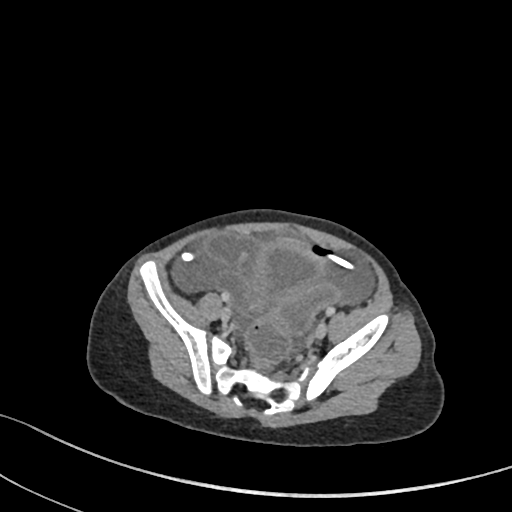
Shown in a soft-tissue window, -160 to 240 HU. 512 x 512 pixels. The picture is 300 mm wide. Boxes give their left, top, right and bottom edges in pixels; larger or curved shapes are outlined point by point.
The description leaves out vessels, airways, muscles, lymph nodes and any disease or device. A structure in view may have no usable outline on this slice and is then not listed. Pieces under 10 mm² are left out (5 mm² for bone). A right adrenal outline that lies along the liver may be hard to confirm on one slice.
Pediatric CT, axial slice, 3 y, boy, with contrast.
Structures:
- Small intestine: outline (286, 227) (303, 232) (316, 244) (361, 254) (375, 275) (370, 296) (359, 303) (342, 305) (342, 288) (334, 281) (323, 279) (326, 269) (319, 258) (305, 246) (280, 238) (267, 239) (260, 247) (254, 276) (256, 310) (237, 335) (232, 329) (231, 299) (227, 290) (186, 293) (172, 280) (170, 268) (177, 256) (208, 232) (261, 233)
- Large intestine: outline (321, 281) (330, 282) (340, 289) (342, 295) (340, 301) (319, 312) (312, 319) (308, 329) (292, 339) (290, 352) (279, 364) (264, 369) (252, 367) (242, 341) (248, 322) (284, 298)
- Urinary bladder: outline (271, 240) (290, 242) (306, 249) (319, 261) (323, 267) (323, 274) (314, 281) (259, 306) (256, 302) (258, 267) (262, 249)
- Bones: outline (146, 263) (149, 263) (166, 300) (173, 310) (185, 322) (202, 330) (205, 334) (209, 363) (209, 391) (207, 393) (202, 391) (196, 382) (190, 356) (181, 336) (158, 309) (146, 288) (140, 272) (142, 266); left=212, top=338, right=231, bottom=364; outline (223, 367) (226, 369) (230, 368) (233, 371) (249, 370) (278, 385) (266, 393) (260, 393) (250, 390) (243, 382) (236, 381) (230, 386) (228, 391) (224, 393) (220, 390) (218, 386) (217, 378) (219, 371); outline (294, 383) (296, 383) (299, 386) (299, 394) (293, 401) (292, 407) (284, 411) (268, 413) (267, 411) (271, 407) (271, 401) (277, 404) (283, 403) (290, 395) (288, 386); outline (378, 316) (385, 316) (387, 322) (375, 343) (356, 360) (340, 370) (318, 395) (310, 399) (308, 398) (306, 394) (308, 385) (316, 373) (320, 362) (335, 346)
- Skin surface: outline (256, 208) (330, 220) (362, 236) (390, 261) (419, 304) (433, 335) (435, 363) (443, 383) (444, 399) (437, 418) (429, 427) (395, 443) (366, 443) (327, 449) (273, 447) (209, 435) (144, 415) (117, 403) (97, 385) (88, 369) (86, 356) (90, 321) (102, 292) (123, 265) (152, 242) (184, 226) (211, 216)